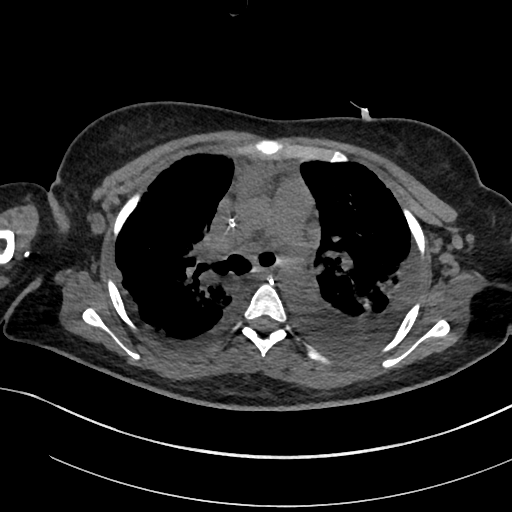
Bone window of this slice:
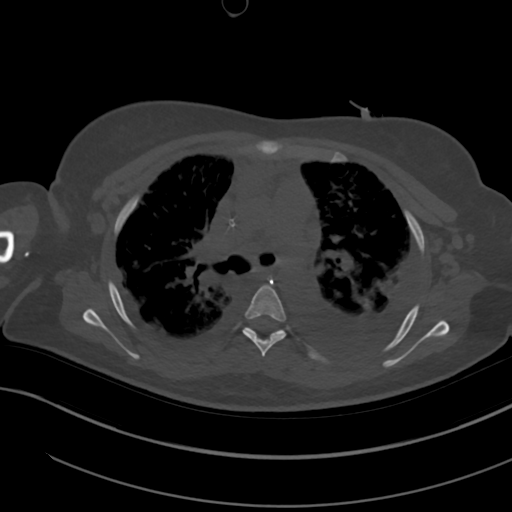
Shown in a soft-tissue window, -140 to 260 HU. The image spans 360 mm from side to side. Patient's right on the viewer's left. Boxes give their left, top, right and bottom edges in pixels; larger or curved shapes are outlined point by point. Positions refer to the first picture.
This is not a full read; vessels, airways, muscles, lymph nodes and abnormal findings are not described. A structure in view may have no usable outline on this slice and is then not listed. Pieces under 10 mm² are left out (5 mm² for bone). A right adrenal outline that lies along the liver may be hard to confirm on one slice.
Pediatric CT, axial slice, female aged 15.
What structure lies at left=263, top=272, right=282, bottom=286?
Esophagus.
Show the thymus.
At left=242, top=160, right=295, bottom=187; area 5.0 cm².
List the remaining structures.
Right lung: outline (196, 154) (225, 157) (233, 163) (233, 174) (217, 203) (209, 227) (205, 225) (203, 236) (191, 243) (184, 256) (194, 262) (185, 268) (183, 284) (195, 282) (198, 292) (207, 300) (212, 298) (210, 288) (220, 288) (229, 300) (224, 303) (220, 299) (216, 303) (221, 316) (208, 329) (191, 337) (174, 337) (141, 317) (138, 303) (122, 283) (124, 276) (116, 264) (116, 240) (128, 217) (160, 173) (175, 162); area 66.0 cm²
Vertebral canal: left=255, top=315, right=277, bottom=332
Left lung: outline (315, 161) (355, 162) (364, 166) (393, 195) (407, 223) (409, 250) (386, 279) (377, 280) (374, 284) (387, 300) (381, 310) (374, 308) (370, 298) (374, 291) (372, 288) (363, 295) (354, 295) (361, 305) (361, 312) (357, 314) (346, 313) (322, 296) (318, 277) (326, 267) (322, 260) (316, 262) (322, 239) (320, 213) (300, 171) (305, 162) with a hole (333, 235) (338, 235) (341, 238) (337, 242) (333, 242) (331, 240) with a hole (327, 249) (343, 249) (352, 257) (354, 268) (348, 277) (334, 273) (340, 269) (336, 265) (337, 260) (321, 259) (320, 254); area 51.9 cm²
Bone: left=1, top=230, right=14, bottom=263; outline (89, 308) (91, 308) (97, 314) (103, 324) (129, 351) (139, 356) (138, 358) (136, 359) (132, 357) (102, 327) (98, 325) (89, 324) (84, 320) (82, 315); outline (109, 282) (111, 282) (117, 289) (125, 314) (131, 322) (132, 326) (120, 316) (114, 307) (109, 293); outline (136, 196) (137, 202) (135, 206) (127, 215) (118, 231) (115, 232) (114, 225) (118, 215) (125, 205); outline (264, 141) (275, 142) (280, 146) (313, 146) (323, 148) (326, 150) (338, 152) (344, 156) (345, 159) (333, 162) (327, 159) (310, 157) (307, 155) (295, 157) (286, 156) (279, 159) (261, 159) (258, 157) (255, 158) (250, 153) (241, 153) (238, 151) (238, 146) (242, 146) (244, 144) (259, 144); outline (245, 327) (248, 327) (253, 330) (256, 335) (262, 340) (268, 339) (272, 333) (278, 330) (283, 330) (285, 335) (283, 338) (276, 341) (265, 352) (265, 354) (262, 355) (261, 351) (253, 341) (243, 333) (242, 330); left=245, top=285, right=285, bottom=321; left=308, top=346, right=328, bottom=363; outline (440, 320) (444, 320) (449, 326) (449, 330) (445, 335) (432, 335) (427, 337) (420, 341) (411, 351) (393, 365) (387, 367) (383, 365) (383, 363) (386, 360) (394, 359) (404, 354); outline (416, 305) (418, 306) (417, 314) (409, 330) (402, 339) (394, 346) (389, 349) (385, 349) (396, 336) (408, 312); outline (405, 210) (408, 211) (415, 219) (423, 234) (423, 251) (420, 249) (408, 224) (404, 212)
Body surface (skin): outline (157, 100) (207, 104) (276, 120) (350, 116) (366, 122) (380, 116) (408, 118) (434, 126) (454, 138) (471, 157) (483, 185) (511, 204) (510, 339) (454, 375) (382, 399) (299, 411) (234, 411) (203, 407) (153, 393) (2, 333) (0, 185) (12, 182) (48, 184) (56, 175) (70, 143) (91, 122) (117, 108)